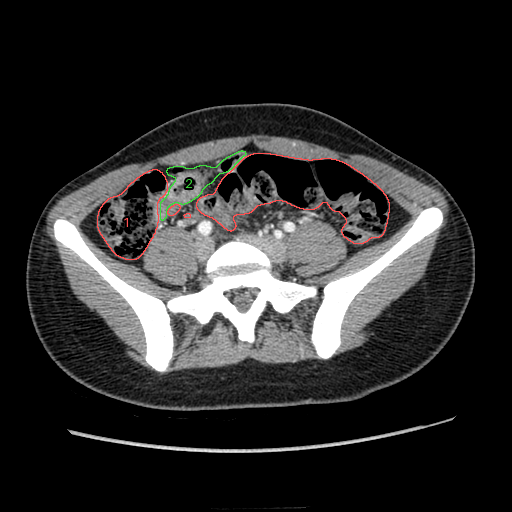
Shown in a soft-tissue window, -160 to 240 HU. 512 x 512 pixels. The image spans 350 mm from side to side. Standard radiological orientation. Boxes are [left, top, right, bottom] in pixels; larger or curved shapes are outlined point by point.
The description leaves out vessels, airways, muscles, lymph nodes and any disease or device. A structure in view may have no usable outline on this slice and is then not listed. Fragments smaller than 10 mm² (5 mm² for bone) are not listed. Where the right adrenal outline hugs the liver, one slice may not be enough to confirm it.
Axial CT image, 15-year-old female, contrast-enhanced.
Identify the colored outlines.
1: large bowel
2: small bowel
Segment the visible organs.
- Large bowel: outline 152,169 162,172 167,181 167,190 157,203 157,227 143,253 136,259 125,259 116,255 100,234 97,227 98,211 108,198 120,194 137,177; [167, 204, 180, 215]; [183, 213, 190, 217]; outline 253,153 309,160 331,158 350,165 375,183 388,199 389,212 383,234 363,243 353,243 341,232 345,218 326,202 314,209 299,208 281,200 261,204 249,213 235,215 236,226 231,231 201,213 196,207 197,200 212,194 221,179 244,157
- Small bowel: outline 241,150 245,151 245,155 231,169 220,173 191,201 184,204 177,202 171,204 166,210 166,217 163,220 160,219 160,202 166,196 170,186 175,180 174,177 167,174 167,168 173,166 193,168 199,165 215,167 226,157
- Bone: outline 60,219 75,227 90,251 114,275 163,303 170,319 173,341 172,354 164,370 157,370 146,361 145,334 132,307 95,269 56,239 54,224; outline 262,268 280,281 313,287 315,294 301,299 286,312 277,311 267,300 254,324 254,338 251,342 241,340 237,328 220,311 215,311 208,321 201,323 195,316 182,311 174,312 167,306 168,302 176,297 201,291 221,274 224,276 243,274 with a hole 240,285 260,289 245,313 240,313 222,293; outline 233,241 240,241 256,247 266,255 269,260 269,266 266,267 256,263 246,263 220,266 218,269 208,272 206,270 207,261 211,255 223,245; outline 428,208 437,208 441,212 441,223 391,261 354,296 342,320 340,344 329,357 324,358 318,355 312,341 312,331 316,314 324,299 324,288 330,282 355,273 381,257 403,237 421,212
- Body surface (skin): outline 259,103 292,104 332,116 423,169 451,195 467,222 475,252 473,289 452,336 423,368 409,378 367,397 334,404 173,412 131,405 84,387 49,356 36,333 28,308 28,251 44,208 70,181 173,118 213,106